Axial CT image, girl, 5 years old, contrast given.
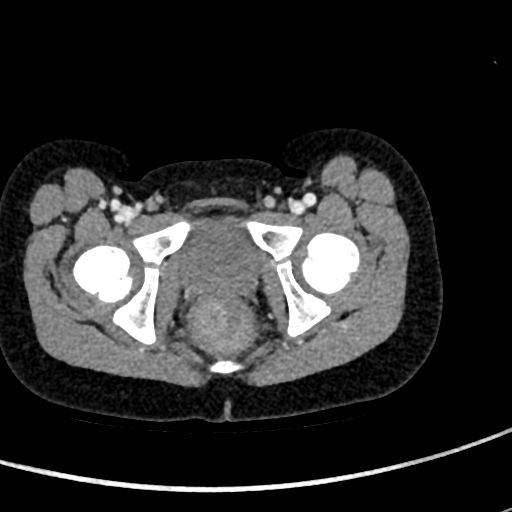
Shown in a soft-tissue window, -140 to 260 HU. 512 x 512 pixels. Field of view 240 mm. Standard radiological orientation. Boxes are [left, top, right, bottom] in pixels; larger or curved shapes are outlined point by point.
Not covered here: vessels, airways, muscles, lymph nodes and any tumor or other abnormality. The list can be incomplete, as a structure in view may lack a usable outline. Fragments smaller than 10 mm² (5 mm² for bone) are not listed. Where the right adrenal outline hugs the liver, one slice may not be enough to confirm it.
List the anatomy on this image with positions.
Urinary bladder: outline 218,222 237,224 247,231 255,248 255,261 249,273 235,285 217,287 198,285 182,267 182,250 195,226. Rectum: outline 215,293 229,294 238,298 249,308 255,318 257,325 255,342 248,351 241,355 234,357 212,355 196,345 188,333 187,315 193,303 201,296. Right proximal femur at outline 101,245 116,246 122,249 131,265 131,288 118,301 103,302 96,296 86,292 76,282 72,272 74,263 85,250. Left proximal femur: outline 326,232 338,233 351,240 357,246 360,256 359,264 350,280 340,290 331,294 322,293 310,286 302,273 302,264 308,253 307,246 310,240 314,236. Other bones at outline 146,267 156,268 159,272 153,308 155,340 150,344 146,344 136,339 113,321 115,312 125,305 141,289 145,277 144,269; outline 182,221 189,225 189,229 182,244 175,251 165,255 159,264 156,264 152,261 145,261 134,245 133,241 137,238 165,229; [211, 361, 239, 372]; outline 252,221 268,225 298,227 301,228 302,233 291,252 285,257 276,260 271,253 262,249 255,242 247,226 247,223; outline 288,260 291,263 292,275 298,285 306,293 322,300 330,308 327,315 302,333 295,336 291,336 288,333 288,301 276,269 278,264. Skin surface at outline 330,127 365,130 395,147 419,178 431,209 443,289 441,319 427,358 401,387 372,401 286,419 245,423 153,423 93,415 51,403 24,386 1,361 1,183 29,151 57,139 92,140 117,149 135,171 144,172 191,160 271,160 296,137.